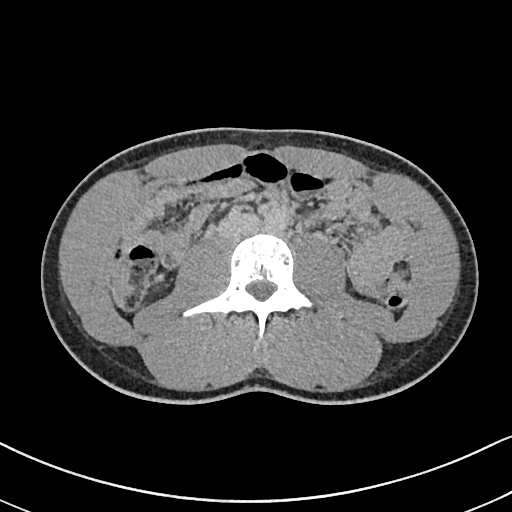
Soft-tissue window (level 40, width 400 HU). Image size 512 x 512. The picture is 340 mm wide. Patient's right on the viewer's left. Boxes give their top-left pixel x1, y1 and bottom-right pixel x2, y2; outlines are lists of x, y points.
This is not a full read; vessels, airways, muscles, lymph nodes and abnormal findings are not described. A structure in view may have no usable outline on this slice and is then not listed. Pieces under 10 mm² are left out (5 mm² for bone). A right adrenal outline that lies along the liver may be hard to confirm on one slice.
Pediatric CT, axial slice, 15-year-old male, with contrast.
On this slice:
Small bowel: outline [260, 150, 326, 182, 338, 179, 351, 181, 368, 196, 378, 223, 383, 228, 390, 224, 399, 233, 406, 252, 395, 265, 399, 276, 389, 285, 382, 300, 360, 293, 348, 274, 349, 261, 359, 239, 356, 219, 346, 215, 307, 226, 304, 219, 318, 203, 307, 199, 296, 201, 284, 187, 276, 185, 258, 187, 219, 201, 185, 198, 174, 202, 163, 220, 169, 228, 175, 228, 195, 206, 216, 205, 172, 269, 161, 264, 159, 253, 149, 243, 122, 242, 127, 227, 153, 195, 231, 165]
Large bowel: x1=110 y1=244 x2=158 y2=311; x1=385 y1=280 x2=410 y2=309
Bone: outline [258, 234, 273, 235, 285, 243, 293, 260, 292, 281, 311, 304, 290, 307, 285, 311, 271, 311, 266, 316, 261, 336, 258, 316, 250, 309, 240, 312, 230, 310, 225, 313, 206, 311, 185, 316, 184, 312, 187, 310, 225, 291, 231, 277, 233, 251, 239, 243] with a hole [266, 278, 278, 288, 265, 301, 256, 300, 244, 289, 252, 280]
Body surface (skin): outline [221, 127, 319, 130, 349, 136, 400, 155, 441, 188, 469, 231, 477, 259, 478, 283, 469, 324, 453, 350, 435, 369, 397, 393, 359, 403, 324, 405, 252, 391, 216, 401, 184, 405, 149, 401, 117, 391, 94, 377, 68, 352, 48, 319, 40, 285, 46, 238, 67, 197, 97, 166, 127, 148, 169, 134]